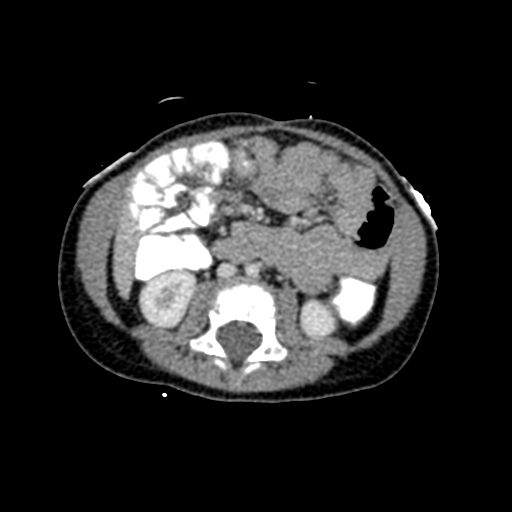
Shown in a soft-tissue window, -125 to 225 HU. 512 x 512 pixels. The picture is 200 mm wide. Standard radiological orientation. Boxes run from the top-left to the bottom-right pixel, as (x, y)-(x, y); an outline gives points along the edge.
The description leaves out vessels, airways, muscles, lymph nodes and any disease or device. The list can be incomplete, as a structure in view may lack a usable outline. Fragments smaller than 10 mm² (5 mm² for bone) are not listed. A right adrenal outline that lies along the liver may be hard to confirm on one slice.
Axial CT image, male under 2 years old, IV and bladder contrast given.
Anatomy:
[{"structure": "liver", "location": ["outline (124, 193) (129, 210) (134, 244) (131, 285) (128, 296) (124, 301) (118, 294) (111, 272) (114, 237)"]},
{"structure": "small bowel", "location": ["outline (253, 134) (265, 134) (282, 145) (309, 141) (363, 164) (386, 186) (395, 205) (396, 221) (381, 281) (369, 282) (340, 273) (337, 284) (330, 291) (308, 294) (272, 267) (258, 261) (216, 259) (210, 245) (216, 238) (230, 236) (233, 221) (247, 220) (292, 228) (301, 234) (317, 224) (334, 223) (329, 212) (319, 205) (285, 214) (267, 205) (251, 191) (239, 203) (223, 203) (220, 206) (222, 219) (214, 227) (206, 225) (195, 231) (162, 230) (134, 234) (128, 193) (133, 180) (149, 161) (178, 146) (208, 140) (224, 142)"]},
{"structure": "large bowel", "location": ["outline (159, 232) (197, 234) (209, 251) (213, 264) (199, 271) (180, 268) (166, 269) (145, 281) (138, 281) (134, 277) (136, 239) (146, 234)", "outline (341, 275) (357, 278) (367, 284) (375, 284) (378, 290) (373, 310) (359, 326) (352, 330) (345, 329) (341, 325) (333, 308) (327, 302) (329, 296) (338, 286) (338, 278)"]},
{"structure": "right kidney", "location": ["outline (172, 270) (192, 274) (197, 281) (195, 289) (187, 309) (175, 327) (170, 329) (156, 327) (148, 323) (142, 315) (138, 299) (139, 294) (142, 287) (148, 281)"]},
{"structure": "left kidney", "location": ["outline (311, 298) (320, 300) (327, 305) (335, 315) (337, 320) (337, 328) (333, 333) (328, 336) (317, 339) (308, 337) (302, 329) (300, 323) (300, 313) (302, 306) (307, 300)"]},
{"structure": "bone", "location": ["outline (242, 284) (248, 287) (258, 286) (270, 295) (275, 320) (273, 332) (279, 345) (286, 351) (286, 354) (279, 360) (260, 360) (259, 365) (248, 372) (245, 370) (255, 363) (249, 361) (248, 358) (263, 340) (262, 333) (250, 321) (231, 319) (216, 328) (214, 336) (225, 354) (223, 357) (195, 349) (190, 344) (192, 340) (197, 340) (205, 335) (212, 327) (209, 313) (212, 310) (217, 314) (220, 312) (216, 302) (220, 292)"]},
{"structure": "body surface (skin)", "location": ["outline (231, 111) (277, 119) (317, 119) (345, 127) (372, 144) (428, 206) (438, 248) (434, 299) (414, 351) (405, 364) (383, 382) (345, 394) (310, 400) (216, 400) (117, 375) (90, 358) (73, 337) (59, 295) (59, 254) (66, 223) (83, 188) (110, 163) (158, 133) (202, 115)"]}]